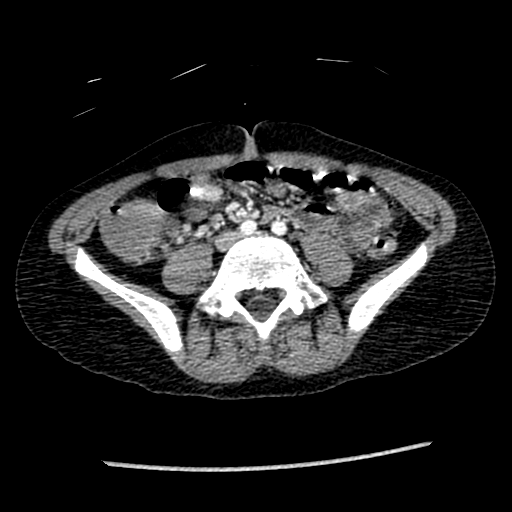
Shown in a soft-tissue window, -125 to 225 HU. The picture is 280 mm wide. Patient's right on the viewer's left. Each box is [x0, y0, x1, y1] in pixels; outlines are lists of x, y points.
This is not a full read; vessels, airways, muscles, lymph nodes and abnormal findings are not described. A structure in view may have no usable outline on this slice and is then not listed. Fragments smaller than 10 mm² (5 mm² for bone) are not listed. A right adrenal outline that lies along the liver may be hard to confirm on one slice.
Axial CT, male, 10 years old, with intravenous contrast.
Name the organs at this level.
Large intestine and small intestine.
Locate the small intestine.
Outline 247,157 260,157 277,166 361,174 384,195 390,207 391,223 374,234 361,253 355,256 331,234 300,227 295,211 303,203 302,197 288,195 277,198 246,187 233,191 204,220 170,227 154,197 163,180 218,170.
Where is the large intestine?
Outline 136,199 152,201 164,215 166,227 154,255 142,264 132,265 121,261 110,252 100,236 98,224 102,213 110,205; [366, 234, 397, 260].
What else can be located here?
Bones: outline 80,250 82,250 103,274 118,284 165,305 175,318 180,338 180,348 176,351 168,349 144,315 131,303 99,282 82,275 75,267 76,256; outline 258,236 281,240 288,245 307,277 326,298 312,307 305,304 299,314 290,308 282,311 265,337 260,334 257,324 265,321 285,297 287,293 283,288 265,286 257,289 254,286 236,292 234,298 251,319 237,311 225,317 217,307 209,312 201,299 216,278 228,251 240,241; outline 421,246 425,248 426,253 426,258 423,264 391,293 364,327 359,330 353,329 350,325 349,319 353,307 361,296 374,284 402,265
Skin surface: outline 276,119 313,126 433,172 450,181 467,197 491,245 495,284 485,318 466,340 441,355 400,371 356,379 318,393 221,400 155,393 99,375 64,359 30,332 16,300 16,267 26,235 47,204 66,190 176,130 204,122 224,121 249,126